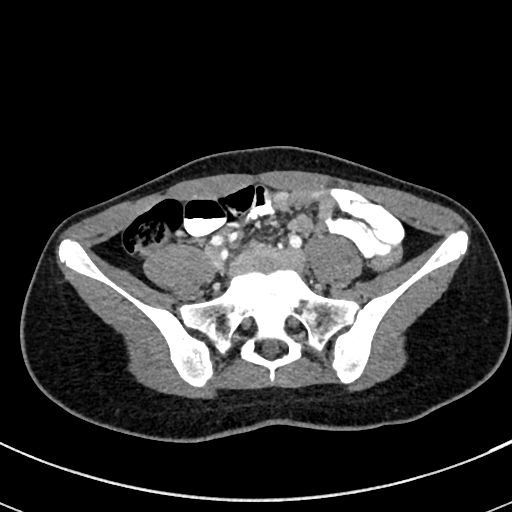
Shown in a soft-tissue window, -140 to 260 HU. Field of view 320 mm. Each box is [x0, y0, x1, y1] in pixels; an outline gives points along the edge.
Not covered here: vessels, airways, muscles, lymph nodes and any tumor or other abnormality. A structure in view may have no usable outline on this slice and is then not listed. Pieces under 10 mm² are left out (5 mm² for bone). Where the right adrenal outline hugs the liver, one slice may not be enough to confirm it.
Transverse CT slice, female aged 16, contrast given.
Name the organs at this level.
Large intestine and small intestine.
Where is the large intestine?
Outline 166,198 174,198 182,203 182,226 173,232 168,244 149,257 133,257 123,248 121,233 139,214; outline 399,243 402,247 403,259 397,265 383,272 378,272 370,266 370,260 372,258 386,255 395,245.
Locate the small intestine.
Outline 256,182 283,192 345,188 378,203 396,217 403,226 403,239 386,253 367,258 344,235 327,233 316,236 287,228 298,214 307,215 315,224 318,200 259,217 241,228 225,225 195,237 187,232 184,206 188,200 218,198 with a hole 336,205 366,222 343,218 334,220 331,215; [247, 239, 259, 247].
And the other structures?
Bones: outline 66,239 78,243 94,265 110,281 143,304 168,311 191,337 203,342 209,353 212,373 202,386 192,385 179,374 170,358 169,346 164,336 135,304 106,283 80,273 66,265 64,260 60,260 59,246; outline 459,231 467,236 465,251 456,259 424,274 397,297 377,325 361,373 350,382 339,378 333,361 336,340 351,328 352,322 347,324 343,321 343,325 318,349 310,344 306,326 289,314 283,321 283,331 300,345 300,356 277,366 272,380 270,370 244,359 241,349 248,340 254,339 253,351 273,361 286,356 289,346 276,337 259,338 258,325 252,315 244,317 236,326 229,346 222,352 206,332 186,325 180,311 184,305 208,302 223,295 235,276 293,270 315,294 355,302 358,306 353,315 355,321 366,304 408,280 451,234
Skin surface: outline 266,146 308,148 345,158 439,192 467,209 487,235 510,284 510,350 493,373 462,397 405,423 353,431 272,425 191,443 153,441 110,431 75,416 49,398 35,383 24,362 20,320 30,280 53,232 76,212 192,160 219,152